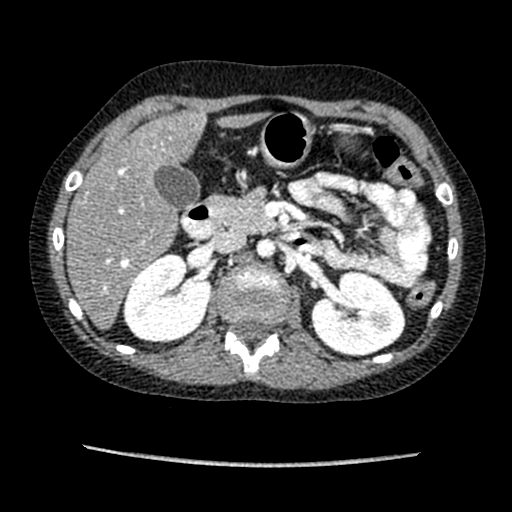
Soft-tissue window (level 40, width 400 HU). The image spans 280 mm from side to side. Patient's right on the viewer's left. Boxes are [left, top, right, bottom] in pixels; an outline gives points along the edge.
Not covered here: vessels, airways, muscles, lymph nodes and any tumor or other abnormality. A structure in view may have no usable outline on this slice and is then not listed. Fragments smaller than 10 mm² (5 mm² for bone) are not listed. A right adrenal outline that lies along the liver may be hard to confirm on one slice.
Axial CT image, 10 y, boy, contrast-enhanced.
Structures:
Liver: outline 178,111 202,111 207,113 207,117 184,161 163,161 149,171 154,193 177,214 173,237 165,250 132,278 112,324 99,328 78,300 69,277 67,227 73,200 91,167 113,145 141,125; [216, 113, 267, 128]; 49.0 cm²
Right kidney: outline 168,254 177,255 183,260 183,283 199,280 209,282 209,298 201,321 191,332 170,341 150,341 136,336 128,326 124,316 125,300 136,276; 16.2 cm²
Gallbladder: [151, 163, 200, 209]; 5.1 cm²
Duodenum: [181, 194, 219, 240]; [281, 231, 317, 252]; 5.4 cm²
Pancreas: [219, 186, 275, 233]; 5.8 cm²
Spinal canal: [235, 321, 266, 341]
Stomach: [260, 111, 312, 169]; 7.4 cm²
Small intestine: outline 318,172 350,176 369,183 383,182 400,189 406,187 421,201 427,213 431,237 427,244 425,272 411,287 397,285 368,271 333,268 319,255 319,245 325,239 332,240 335,247 345,254 372,255 383,218 365,196 342,189 332,191 352,211 352,215 345,219 296,201 287,184; 24.6 cm²
Left kidney: outline 348,272 366,274 381,282 398,303 404,318 403,329 395,340 364,355 351,355 332,348 321,340 312,323 315,303 334,295 341,277; 16.7 cm²
Large intestine: outline 379,133 386,133 393,137 406,155 416,165 424,180 424,185 422,187 413,188 407,185 394,184 378,172 372,155 370,142 372,137; [405, 279, 436, 310]; 7.4 cm²
Bones: [52, 228, 63, 250]; [65, 171, 81, 190]; [70, 299, 81, 318]; [117, 345, 134, 353]; outline 229,332 232,333 245,346 250,356 252,356 257,349 263,345 271,335 274,334 276,335 278,341 278,350 271,355 262,356 258,362 258,368 255,371 245,371 244,363 241,357 237,353 231,353 230,350 226,349 225,347 226,335; [231, 274, 280, 292]; [374, 354, 391, 362]; [431, 302, 441, 317]; [436, 183, 451, 203]; [448, 238, 457, 258]
Skin surface: outline 186,60 361,66 398,81 422,103 475,189 485,234 483,279 471,323 456,347 429,373 400,391 362,401 193,401 136,393 107,383 80,366 56,340 36,301 29,263 30,223 42,181 66,145 125,83 155,66